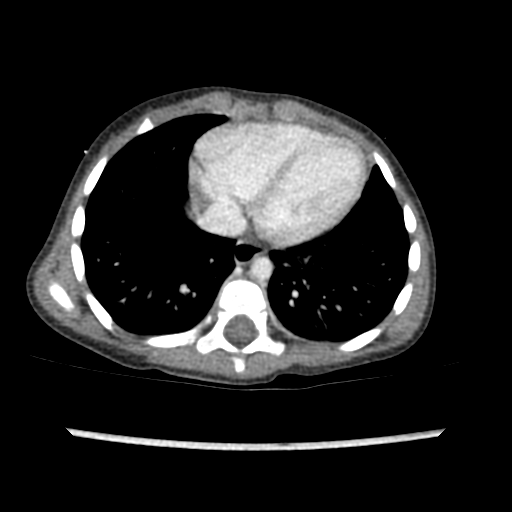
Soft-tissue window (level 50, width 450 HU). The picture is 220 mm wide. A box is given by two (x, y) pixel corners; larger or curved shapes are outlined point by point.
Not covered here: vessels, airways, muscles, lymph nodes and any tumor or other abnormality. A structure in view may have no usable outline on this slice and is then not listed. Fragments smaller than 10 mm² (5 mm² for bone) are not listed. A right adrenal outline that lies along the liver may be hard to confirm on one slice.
Transverse CT slice, male aged 2, with intravenous and oral contrast.
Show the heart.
Outline (240, 121) (295, 123) (354, 142) (363, 150) (367, 160) (359, 195) (330, 228) (286, 245) (230, 237) (200, 226) (194, 217) (190, 197) (192, 152) (205, 133); 33.3 cm².
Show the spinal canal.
Outline (238, 316) (242, 316) (248, 319) (253, 325) (253, 337) (250, 341) (243, 345) (237, 345) (232, 342) (226, 333) (226, 328) (228, 324).
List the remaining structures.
Right lung: outline (194, 114) (214, 114) (224, 119) (200, 135) (191, 148) (187, 159) (183, 212) (204, 232) (234, 240) (236, 245) (242, 246) (243, 257) (234, 262) (211, 306) (194, 325) (167, 333) (132, 332) (113, 319) (88, 284) (81, 246) (86, 206) (105, 167) (128, 142) (174, 118); 41.6 cm²
Left lung: outline (374, 167) (379, 169) (401, 210) (409, 246) (405, 279) (390, 308) (374, 325) (348, 337) (328, 333) (322, 311) (329, 308) (323, 302) (315, 307) (324, 327) (322, 330) (316, 325) (309, 331) (286, 323) (270, 303) (270, 280) (281, 268) (301, 272) (315, 267) (312, 259) (317, 253) (313, 246) (328, 236) (357, 204) with a hole (294, 286) (300, 297) (296, 307) (290, 308) (287, 298); 23.3 cm²
Esophagus: outline (240, 240) (248, 240) (257, 243) (266, 247) (268, 251) (266, 254) (258, 255) (249, 263) (238, 264) (234, 258) (234, 251) (236, 243); 1.1 cm²
Bones: (49, 283)-(73, 309); (71, 206)-(84, 236); (71, 244)-(84, 280); (84, 157)-(106, 194); (86, 294)-(111, 329); (138, 118)-(152, 133); outline (194, 329) (196, 329) (196, 331) (193, 341) (183, 345) (177, 345) (173, 347) (159, 347) (151, 345) (147, 342) (149, 339) (154, 337) (171, 334) (180, 334); outline (234, 280) (245, 280) (254, 283) (261, 290) (266, 303) (264, 309) (266, 312) (266, 334) (273, 342) (283, 345) (283, 350) (279, 354) (260, 350) (251, 353) (242, 351) (259, 335) (254, 322) (243, 313) (231, 317) (222, 332) (224, 338) (237, 349) (236, 352) (221, 347) (206, 353) (202, 353) (197, 349) (198, 340) (213, 329) (218, 320) (218, 313) (224, 310) (219, 305) (224, 286); (233, 358)-(244, 371); (340, 329)-(380, 351); (374, 153)-(395, 187); (394, 284)-(412, 314); (404, 205)-(416, 232); (409, 241)-(420, 271)
Skin surface: outline (200, 87) (232, 87) (313, 100) (359, 121) (387, 146) (423, 210) (435, 258) (435, 293) (431, 313) (422, 333) (409, 347) (387, 359) (332, 373) (286, 377) (255, 385) (221, 385) (120, 365) (61, 335) (40, 317) (30, 301) (28, 275) (90, 146) (113, 121) (135, 106) (158, 96)